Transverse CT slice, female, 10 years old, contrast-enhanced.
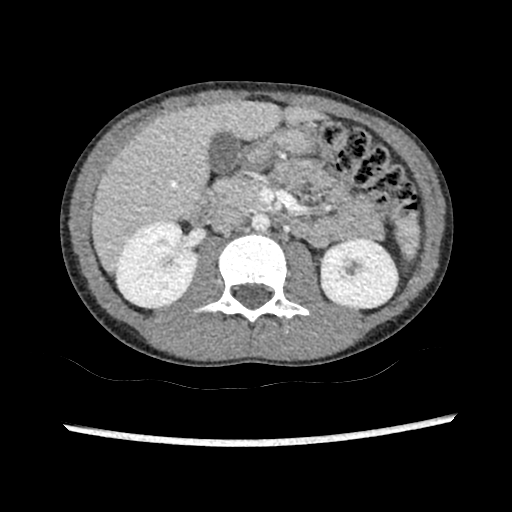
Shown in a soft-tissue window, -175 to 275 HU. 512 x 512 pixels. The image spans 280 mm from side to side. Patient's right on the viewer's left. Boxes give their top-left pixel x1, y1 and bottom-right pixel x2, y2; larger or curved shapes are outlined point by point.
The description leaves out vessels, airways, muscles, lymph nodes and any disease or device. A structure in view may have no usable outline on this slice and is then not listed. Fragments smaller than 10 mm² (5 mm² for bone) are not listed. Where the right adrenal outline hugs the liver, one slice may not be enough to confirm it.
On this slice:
Liver at outline [228, 101, 261, 101, 283, 108, 304, 107, 322, 112, 326, 117, 289, 120, 252, 140, 225, 128, 216, 130, 206, 145, 206, 180, 190, 213, 185, 217, 157, 218, 141, 224, 121, 246, 113, 273, 107, 272, 94, 244, 91, 216, 102, 176, 110, 163, 131, 137, 154, 118, 183, 108]; 42.4 cm². The right kidney is at outline [164, 219, 173, 220, 180, 225, 182, 243, 196, 252, 199, 258, 188, 287, 178, 299, 162, 307, 143, 307, 129, 301, 120, 292, 116, 282, 116, 268, 121, 251, 131, 235, 145, 223]; 16.3 cm². Duodenum: outline [206, 186, 208, 186, 211, 189, 214, 195, 221, 200, 223, 204, 215, 211, 206, 223, 201, 225, 194, 225, 188, 220, 188, 217, 194, 210, 200, 194]; x1=232 y1=157 x2=248 y2=174; x1=277 y1=212 x2=291 y2=223; 3.2 cm². Gallbladder at x1=208 y1=130 x2=239 y2=173; 3.5 cm². Pancreas at x1=212 y1=175 x2=266 y2=209; 4.2 cm². Spinal canal at x1=234 y1=284 x2=268 y2=309. The stomach is at outline [290, 122, 305, 122, 309, 124, 318, 137, 319, 150, 313, 155, 292, 156, 278, 149, 273, 154, 267, 167, 258, 170, 250, 168, 244, 159, 243, 149, 276, 128]; 6.5 cm². The small intestine is at outline [296, 157, 319, 162, 362, 192, 370, 200, 383, 226, 385, 238, 382, 241, 352, 236, 317, 249, 297, 235, 292, 229, 292, 216, 311, 213, 315, 200, 308, 193, 295, 192, 283, 186, 268, 174, 270, 165, 276, 159]; 17.6 cm². The large intestine is at outline [324, 121, 341, 121, 360, 127, 383, 144, 389, 150, 391, 161, 402, 165, 406, 176, 416, 186, 422, 200, 421, 212, 410, 211, 392, 221, 387, 219, 362, 189, 353, 185, 345, 175, 321, 158, 318, 155, 322, 148, 318, 129]; 16.2 cm². The left kidney is at outline [354, 238, 371, 240, 382, 247, 397, 271, 397, 285, 392, 295, 374, 307, 351, 307, 336, 303, 325, 294, 320, 282, 322, 259, 327, 250, 335, 244]; 13.2 cm². The spleen is at x1=395 y1=213 x2=420 y2=263; 2.9 cm². Bones at outline [250, 235, 264, 236, 279, 246, 286, 268, 282, 286, 284, 297, 289, 302, 305, 308, 309, 312, 307, 315, 294, 314, 286, 317, 265, 312, 251, 321, 239, 312, 227, 314, 221, 310, 200, 309, 219, 300, 224, 292, 225, 284, 219, 267, 219, 258, 224, 249, 234, 240] with a hole [254, 281, 270, 286, 275, 293, 261, 307, 249, 310, 231, 296, 229, 287, 233, 284]. Skin surface: outline [220, 80, 301, 84, 336, 92, 395, 119, 428, 149, 449, 192, 453, 220, 451, 250, 444, 275, 432, 297, 394, 334, 347, 357, 316, 365, 239, 363, 201, 367, 164, 361, 126, 345, 103, 327, 83, 303, 66, 269, 60, 239, 62, 199, 70, 173, 81, 153, 94, 136, 126, 108, 177, 87].